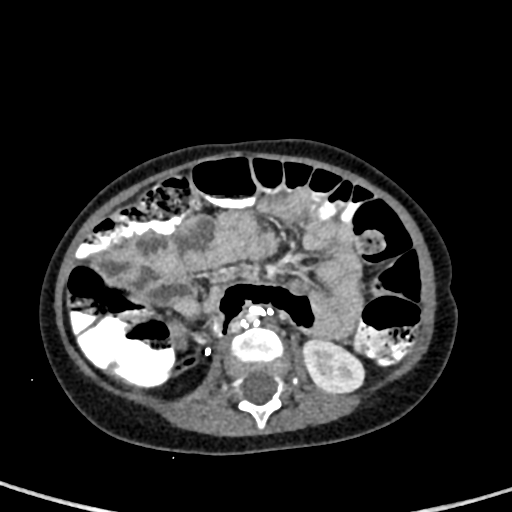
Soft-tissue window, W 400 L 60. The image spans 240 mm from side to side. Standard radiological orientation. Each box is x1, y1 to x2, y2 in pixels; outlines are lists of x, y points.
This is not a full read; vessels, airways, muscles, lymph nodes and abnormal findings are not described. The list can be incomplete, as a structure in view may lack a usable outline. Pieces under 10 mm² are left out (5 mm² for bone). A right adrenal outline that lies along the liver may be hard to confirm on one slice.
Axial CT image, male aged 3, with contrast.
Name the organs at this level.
Large intestine, small intestine, spinal canal and left kidney.
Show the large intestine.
Outline [224, 155, 266, 156, 320, 166, 370, 188, 396, 210, 415, 240, 423, 274, 419, 332, 407, 357, 382, 367, 354, 352, 352, 341, 360, 311, 371, 293, 372, 275, 384, 264, 362, 264, 351, 228, 345, 221, 311, 219, 310, 194, 305, 188, 289, 193, 261, 194, 251, 207, 243, 209, 204, 205, 170, 235, 141, 235, 87, 262, 96, 267, 103, 278, 132, 289, 154, 307, 171, 328, 175, 359, 195, 355, 199, 359, 197, 364, 155, 387, 133, 387, 113, 380, 83, 355, 70, 327, 66, 300, 68, 270, 83, 236, 114, 209, 135, 202, 154, 183, 171, 175, 188, 173, 199, 160].
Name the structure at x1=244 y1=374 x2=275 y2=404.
Spinal canal.
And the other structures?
- Small intestine: outline [302, 190, 308, 194, 307, 217, 310, 221, 340, 221, 348, 226, 362, 267, 363, 302, 354, 330, 344, 339, 303, 335, 286, 315, 276, 309, 250, 305, 230, 325, 229, 334, 220, 339, 210, 335, 207, 317, 197, 318, 189, 331, 188, 347, 179, 351, 168, 321, 177, 318, 178, 313, 170, 307, 152, 304, 128, 285, 105, 278, 91, 263, 98, 256, 141, 237, 172, 236, 196, 214, 216, 215, 228, 210, 248, 210, 263, 196]
- Left kidney: outline [313, 339, 336, 344, 360, 361, 364, 369, 364, 378, 357, 389, 348, 393, 334, 394, 320, 388, 313, 381, 306, 368, 302, 350, 304, 344]
- Skeleton: x1=232 y1=328 x2=282 y2=361; outline [275, 394, 278, 397, 281, 404, 277, 409, 275, 409, 269, 414, 265, 420, 263, 427, 261, 428, 258, 426, 256, 419, 250, 412, 242, 410, 238, 406, 239, 403, 244, 400, 254, 405, 262, 406, 267, 403]
- Outer skin contour: outline [275, 139, 321, 142, 357, 156, 405, 191, 433, 223, 449, 255, 457, 314, 453, 345, 439, 377, 425, 396, 395, 421, 364, 435, 324, 445, 242, 455, 190, 455, 133, 445, 104, 432, 77, 409, 61, 387, 49, 363, 40, 332, 42, 284, 61, 238, 98, 192, 147, 160, 193, 146]